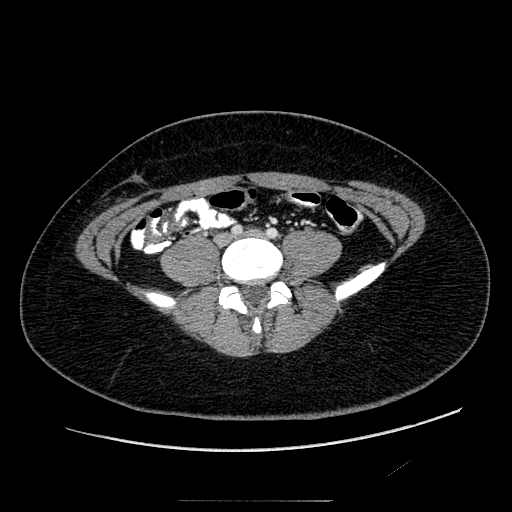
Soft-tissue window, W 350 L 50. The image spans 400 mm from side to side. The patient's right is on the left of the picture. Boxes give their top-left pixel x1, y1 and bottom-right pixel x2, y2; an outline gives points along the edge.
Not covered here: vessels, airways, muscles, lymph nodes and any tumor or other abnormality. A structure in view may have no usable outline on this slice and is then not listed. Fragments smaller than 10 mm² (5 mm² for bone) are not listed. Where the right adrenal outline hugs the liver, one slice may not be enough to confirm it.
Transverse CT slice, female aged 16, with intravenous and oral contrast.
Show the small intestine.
Outline [194, 198, 204, 199, 212, 209, 229, 216, 236, 221, 232, 225, 224, 228, 202, 228, 199, 226, 196, 217, 190, 213, 187, 216, 188, 222, 185, 227, 167, 234, 163, 233, 161, 229, 161, 223, 165, 215, 180, 201].
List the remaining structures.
Large intestine: outline [157, 206, 163, 207, 163, 212, 157, 224, 157, 229, 171, 243, 158, 251, 152, 253, 143, 253, 134, 248, 131, 243, 132, 229, 135, 223, 143, 215]; outline [229, 187, 253, 187, 256, 191, 256, 198, 254, 201, 248, 203, 241, 209, 236, 211, 218, 209, 211, 206, 208, 203, 209, 198, 215, 192]; x1=272 y1=196 x2=279 y2=202; outline [291, 190, 316, 192, 321, 196, 321, 202, 319, 205, 314, 207, 296, 205, 288, 201, 285, 196, 286, 193]; outline [331, 195, 339, 196, 360, 212, 362, 215, 362, 220, 357, 228, 352, 231, 345, 232, 340, 230, 335, 225, 324, 207, 325, 200]
Bones: outline [151, 293, 156, 293, 171, 298, 171, 305, 158, 305, 149, 297, 149, 294]; outline [228, 286, 234, 286, 237, 289, 236, 292, 240, 295, 240, 299, 246, 307, 245, 313, 242, 313, 233, 308, 224, 308, 219, 303, 219, 293, 221, 289]; outline [246, 238, 257, 238, 272, 244, 281, 254, 281, 265, 273, 273, 261, 278, 237, 280, 229, 276, 222, 266, 222, 257, 230, 245, 238, 240]; x1=253 y1=318 x2=260 y2=332; outline [280, 281, 283, 282, 288, 288, 291, 296, 287, 299, 287, 302, 284, 304, 278, 304, 272, 307, 268, 307, 268, 303, 271, 299, 271, 286, 272, 284]; outline [380, 264, 383, 265, 383, 269, 369, 283, 349, 295, 339, 299, 337, 298, 336, 291, 339, 286, 352, 280, 364, 271]
Skin surface: outline [237, 110, 308, 114, 370, 134, 414, 160, 456, 200, 477, 231, 487, 255, 489, 301, 477, 339, 450, 370, 423, 389, 368, 411, 315, 420, 227, 421, 130, 409, 75, 385, 36, 355, 22, 330, 20, 287, 28, 258, 58, 209, 111, 158, 142, 136, 186, 118]